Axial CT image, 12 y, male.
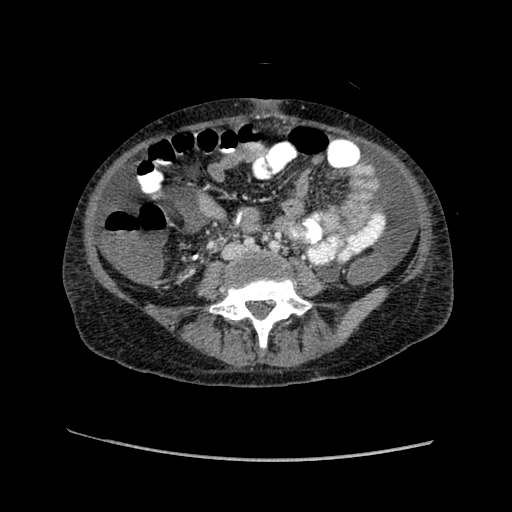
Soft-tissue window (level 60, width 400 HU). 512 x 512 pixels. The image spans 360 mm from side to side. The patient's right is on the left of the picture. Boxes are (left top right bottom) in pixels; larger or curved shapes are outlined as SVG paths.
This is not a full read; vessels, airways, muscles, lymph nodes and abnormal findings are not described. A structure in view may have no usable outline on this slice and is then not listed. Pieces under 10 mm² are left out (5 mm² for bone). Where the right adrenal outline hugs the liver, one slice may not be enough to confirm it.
On this slice:
| Organ or tissue | Where |
|---|---|
| Large intestine | outline M141 200H150L158 204L169 225V235L160 250L163 259L162 270L153 283L139 282L120 273L102 249L101 228L106 215L112 210L131 207Z; outline M374 253H379L385 258V274L377 281L368 285H349L347 283L346 278L348 268L351 262L357 258Z |
| Small intestine | outline M241 122H253L270 141L283 140L294 126H311L334 140L345 138L353 142L360 152L358 162L372 165L379 181L373 199L384 213L385 223L377 240L346 261L331 266H315L299 245L279 230L250 235L235 228L236 214L243 208H254L265 226L281 216L284 213L281 204L293 194L304 171L309 173L304 218L343 201L349 193L352 169L349 166L335 167L327 158L315 164L309 156L300 154L268 180L256 178L252 173V163L248 161L226 169L224 180L220 182L207 169L208 163L222 158L220 151L208 154L189 152L162 169V199L146 195L137 184L134 167L140 152L149 143L178 132Z; outline M199 189L206 191L214 198L225 210L227 214L225 217L220 219H212L202 214L198 207Z |
| Bones | outline M287 280L291 282L296 295L309 303L310 307L299 315L292 312L286 318L274 321L267 333V341L264 347L260 346L258 332L249 316L234 320L221 313L210 311L212 306L219 304L229 295L228 291L231 289L238 290L251 283L260 281L278 283Z with a hole M255 299H272L276 303L265 319H256L245 306L247 300Z |
| Skin surface | outline M224 98H287L337 108L383 132L417 163L438 197L451 247L453 302L449 316L439 330L357 373L277 387H232L177 381L125 367L98 355L84 343L64 289L62 262L70 224L86 185L122 143L149 123L182 108Z |